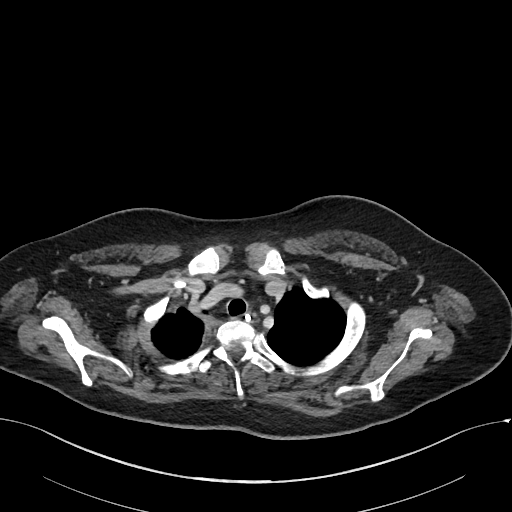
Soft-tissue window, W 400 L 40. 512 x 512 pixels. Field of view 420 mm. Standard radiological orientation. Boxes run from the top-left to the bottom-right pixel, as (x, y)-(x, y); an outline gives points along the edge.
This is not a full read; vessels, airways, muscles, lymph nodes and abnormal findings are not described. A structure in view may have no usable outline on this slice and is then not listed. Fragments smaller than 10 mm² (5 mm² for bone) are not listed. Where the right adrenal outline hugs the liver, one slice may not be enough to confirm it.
Axial CT image, 15-year-old boy, contrast given.
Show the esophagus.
At (240, 312)-(259, 326); 1.4 cm².
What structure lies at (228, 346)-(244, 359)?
Spinal canal.
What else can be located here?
Right lung: (152, 308)-(203, 358); 12.6 cm²
Left lung: outline (295, 288) (302, 290) (312, 300) (323, 298) (332, 300) (345, 315) (345, 327) (339, 342) (320, 359) (307, 365) (290, 363) (268, 344) (268, 333) (274, 325) (274, 311) (284, 295); 29.1 cm²
Bones: outline (53, 316) (61, 318) (66, 323) (74, 339) (80, 345) (98, 354) (118, 360) (125, 367) (126, 366) (131, 370) (131, 377) (129, 377) (128, 374) (119, 365) (110, 359) (88, 353) (83, 356) (82, 364) (87, 376) (91, 380) (91, 384) (85, 384) (82, 381) (82, 373) (80, 368) (66, 349) (62, 337) (55, 330) (46, 328) (42, 324) (45, 319); outline (166, 297) (168, 299) (163, 313) (158, 318) (151, 321) (147, 321) (144, 317) (146, 310); outline (204, 350) (207, 350) (207, 352) (199, 362) (200, 364) (206, 362) (209, 363) (209, 366) (204, 371) (200, 370) (199, 364) (186, 373) (178, 372) (171, 374) (163, 369) (165, 366) (172, 366) (179, 362) (187, 360); (189, 248)-(219, 274); outline (221, 346) (223, 347) (227, 358) (231, 364) (221, 359) (214, 353) (214, 350); outline (352, 304) (359, 306) (364, 316) (363, 330) (357, 343) (339, 363) (308, 377) (292, 376) (286, 373) (280, 364) (272, 360) (270, 362) (273, 369) (267, 371) (253, 363) (250, 358) (242, 359) (246, 352) (246, 348) (242, 343) (246, 339) (245, 337) (231, 339) (224, 344) (217, 336) (218, 329) (223, 324) (236, 321) (242, 322) (253, 329) (255, 337) (260, 334) (263, 335) (269, 348) (285, 363) (299, 368) (314, 367) (325, 360) (342, 341) (347, 325) (348, 310) with a hole (252, 338) (258, 349) (268, 359) (264, 359) (252, 350) (250, 341); (236, 372)-(242, 395); (258, 250)-(284, 274); outline (304, 280) (306, 280) (316, 290) (319, 291) (325, 288) (328, 292) (328, 295) (315, 297) (310, 296) (304, 290); outline (415, 328) (429, 329) (431, 331) (431, 335) (428, 338) (416, 337) (411, 341) (407, 347) (405, 355) (390, 370) (385, 377) (382, 384) (383, 396) (381, 398) (373, 400) (371, 397) (371, 392) (368, 388) (355, 390) (349, 389) (337, 393) (337, 391) (343, 386) (351, 387) (356, 386) (358, 384) (364, 386) (381, 377) (400, 357) (408, 341) (410, 332)
Skin surface: outline (332, 194) (364, 198) (396, 212) (433, 238) (468, 256) (499, 285) (511, 303) (511, 348) (494, 369) (402, 417) (354, 433) (315, 439) (268, 439) (242, 431) (183, 429) (101, 413) (0, 368) (1, 256) (25, 244) (130, 208) (160, 208) (200, 219) (248, 219) (281, 212) (313, 198)